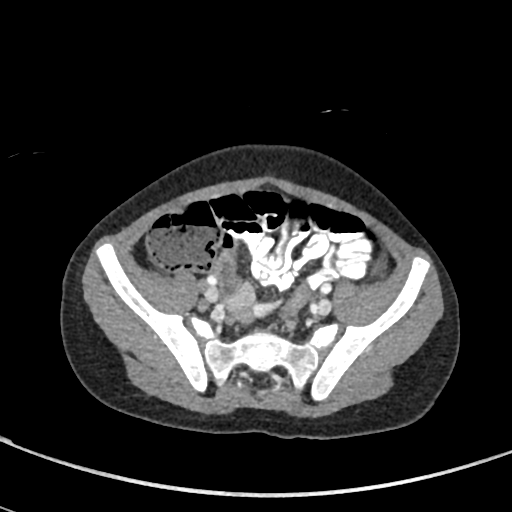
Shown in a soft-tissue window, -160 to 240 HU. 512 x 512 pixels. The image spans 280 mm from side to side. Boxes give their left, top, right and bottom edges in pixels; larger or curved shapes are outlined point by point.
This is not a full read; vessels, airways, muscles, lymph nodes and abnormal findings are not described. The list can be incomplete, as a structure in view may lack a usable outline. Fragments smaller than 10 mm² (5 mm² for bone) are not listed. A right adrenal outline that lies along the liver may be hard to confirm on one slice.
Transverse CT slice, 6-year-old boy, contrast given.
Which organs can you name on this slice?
Large bowel and small bowel.
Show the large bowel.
Outline (200, 199) (208, 202) (221, 230) (221, 240) (213, 266) (205, 273) (187, 269) (169, 273) (149, 257) (145, 246) (146, 230) (158, 215) (169, 210) (181, 210) (190, 202); outline (301, 284) (304, 284) (311, 292) (311, 298) (297, 313) (296, 316) (298, 320) (281, 318) (279, 315) (280, 308) (296, 288); left=289, top=200, right=307, bottom=218; left=369, top=248, right=389, bottom=278.
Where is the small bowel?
Outline (250, 189) (268, 189) (286, 195) (290, 199) (288, 217) (292, 220) (306, 218) (308, 203) (312, 201) (360, 217) (365, 224) (366, 236) (373, 242) (372, 260) (364, 276) (357, 280) (339, 277) (325, 281) (315, 289) (303, 280) (271, 313) (245, 327) (239, 325) (221, 298) (219, 280) (214, 271) (223, 230) (209, 200) (220, 194) with a hole (240, 243) (244, 243) (250, 252) (252, 276) (264, 287) (275, 285) (280, 291) (277, 300) (260, 302) (251, 282) (237, 274).
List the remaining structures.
- Bone: outline (104, 244) (111, 245) (129, 282) (154, 309) (164, 314) (181, 316) (181, 322) (196, 341) (202, 358) (207, 379) (202, 391) (191, 384) (175, 356) (161, 338) (115, 290) (97, 253) (97, 250); left=192, top=318, right=213, bottom=338; outline (333, 324) (337, 326) (333, 339) (327, 345) (315, 349) (317, 364) (310, 370) (300, 387) (295, 385) (288, 368) (280, 363) (264, 370) (255, 369) (241, 361) (231, 366) (224, 379) (217, 379) (206, 359) (205, 350) (209, 341) (217, 340) (223, 344) (232, 344) (247, 336) (266, 334) (296, 346) (305, 346) (318, 329); outline (417, 257) (425, 260) (429, 266) (410, 307) (363, 349) (324, 398) (315, 399) (312, 395) (314, 379) (334, 346) (344, 335) (346, 328) (369, 325) (381, 316) (396, 300) (405, 285) (412, 263)
- Body surface (skin): outline (250, 143) (302, 146) (348, 165) (395, 204) (443, 263) (457, 297) (459, 349) (451, 375) (437, 400) (414, 423) (382, 433) (330, 440) (288, 439) (257, 433) (221, 435) (191, 432) (155, 425) (116, 411) (91, 395) (75, 375) (62, 342) (60, 300) (66, 267) (81, 241) (110, 211) (170, 170) (202, 154)